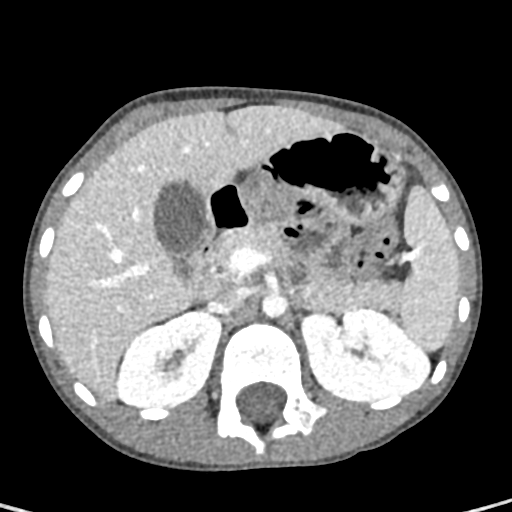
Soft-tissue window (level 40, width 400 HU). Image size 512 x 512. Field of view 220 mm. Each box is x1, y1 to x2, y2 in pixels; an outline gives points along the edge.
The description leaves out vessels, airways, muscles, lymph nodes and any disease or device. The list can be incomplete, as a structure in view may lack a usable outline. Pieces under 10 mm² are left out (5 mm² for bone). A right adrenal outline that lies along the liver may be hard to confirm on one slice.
Axial CT image, male aged 6, with contrast.
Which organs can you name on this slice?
Spinal canal, liver, gallbladder, spleen, stomach, pancreas, duodenum, small intestine, large intestine, right kidney and left kidney.
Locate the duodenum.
Outline [225, 182, 233, 182, 238, 186, 243, 203, 251, 217, 251, 223, 245, 229, 228, 232, 214, 245, 203, 264, 197, 295, 191, 299, 188, 296, 187, 289, 188, 280, 195, 270, 191, 255, 203, 244, 210, 232, 208, 195, 217, 186]; 4.7 cm².
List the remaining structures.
Spinal canal: outline [256, 383, 274, 384, 280, 387, 285, 393, 285, 402, 281, 410, 276, 415, 266, 420, 255, 420, 247, 417, 241, 412, 237, 404, 239, 394, 248, 386]
Liver: outline [252, 106, 303, 110, 343, 127, 286, 141, 251, 167, 237, 170, 230, 179, 218, 183, 207, 193, 193, 179, 184, 176, 171, 177, 159, 185, 151, 204, 151, 233, 156, 245, 169, 258, 172, 272, 185, 287, 189, 304, 185, 309, 147, 325, 131, 338, 117, 362, 115, 398, 112, 401, 102, 398, 64, 362, 56, 344, 48, 308, 50, 259, 69, 206, 100, 164, 138, 132, 177, 117, 201, 112, 225, 114]; 57.5 cm²
Gallbladder: outline [174, 178, 184, 178, 194, 182, 203, 194, 207, 209, 206, 233, 187, 254, 193, 264, 193, 270, 186, 276, 181, 276, 174, 271, 171, 257, 161, 248, 152, 229, 152, 211, 156, 195, 164, 183]; 7.2 cm²
Spleen: outline [415, 185, 427, 192, 441, 213, 453, 241, 458, 266, 451, 326, 445, 341, 434, 351, 418, 345, 400, 321, 400, 300, 412, 256, 412, 249, 405, 240, 405, 211]; 13.1 cm²
Stomach: outline [336, 131, 350, 131, 367, 138, 399, 167, 402, 187, 393, 208, 378, 221, 353, 224, 322, 201, 299, 195, 292, 198, 278, 216, 265, 220, 255, 218, 242, 193, 244, 180, 277, 148, 301, 138]; 19.4 cm²
Pancreas: outline [259, 223, 271, 224, 277, 229, 284, 254, 282, 261, 277, 260, 269, 253, 259, 251, 246, 245, 240, 245, 234, 248, 229, 254, 229, 262, 211, 261, 208, 259, 214, 248, 226, 235, 232, 232, 248, 230]; outline [318, 281, 398, 281, 401, 288, 397, 310, 392, 312, 384, 308, 366, 306, 357, 306, 339, 312, 309, 310, 304, 307, 300, 300, 300, 289, 304, 284]; 8.3 cm²
Small intestine: outline [299, 197, 316, 200, 348, 225, 350, 249, 347, 279, 311, 280, 302, 283, 297, 289, 288, 285, 284, 275, 285, 252, 279, 221, 291, 202]; 9.5 cm²
Large intestine: outline [389, 216, 393, 217, 396, 225, 398, 243, 394, 252, 381, 263, 381, 277, 373, 280, 365, 280, 354, 276, 350, 270, 350, 261, 355, 236, 367, 226, 376, 224]; 4.0 cm²
Right kidney: outline [190, 312, 209, 314, 221, 325, 213, 360, 202, 386, 188, 399, 174, 405, 139, 407, 121, 400, 117, 393, 117, 379, 130, 343, 144, 330]; 13.5 cm²
Left kidney: outline [358, 308, 386, 316, 426, 354, 429, 372, 417, 388, 385, 399, 356, 401, 329, 392, 317, 380, 302, 334, 303, 320, 310, 315, 322, 315, 333, 318, 342, 326, 344, 314]; 16.3 cm²
Bones: x1=39 y1=228 x2=54 y2=256; x1=39 y1=316 x2=52 y2=346; x1=62 y1=173 x2=83 y2=196; x1=74 y1=382 x2=95 y2=405; x1=140 y1=408 x2=168 y2=420; outline [254, 324, 277, 328, 291, 340, 298, 354, 303, 391, 317, 409, 325, 409, 307, 434, 298, 430, 274, 437, 274, 430, 288, 423, 283, 416, 286, 391, 280, 385, 264, 380, 242, 387, 234, 400, 239, 421, 251, 427, 263, 443, 261, 453, 257, 453, 255, 446, 242, 437, 222, 437, 218, 433, 224, 353, 237, 332]; x1=371 y1=396 x2=400 y2=409; x1=431 y1=184 x2=449 y2=201; x1=431 y1=361 x2=445 y2=383; x1=454 y1=227 x2=468 y2=250; x1=458 y1=297 x2=469 y2=321
Skin surface: outline [192, 86, 296, 90, 371, 106, 414, 131, 445, 165, 461, 190, 475, 225, 481, 253, 482, 295, 475, 335, 463, 367, 442, 401, 423, 419, 383, 445, 340, 461, 315, 466, 231, 473, 163, 469, 136, 461, 95, 435, 65, 405, 44, 373, 26, 326, 22, 286, 28, 240, 46, 192, 78, 149, 122, 106, 152, 92]